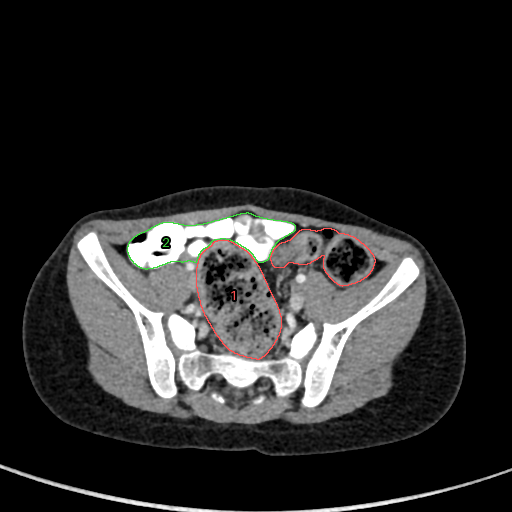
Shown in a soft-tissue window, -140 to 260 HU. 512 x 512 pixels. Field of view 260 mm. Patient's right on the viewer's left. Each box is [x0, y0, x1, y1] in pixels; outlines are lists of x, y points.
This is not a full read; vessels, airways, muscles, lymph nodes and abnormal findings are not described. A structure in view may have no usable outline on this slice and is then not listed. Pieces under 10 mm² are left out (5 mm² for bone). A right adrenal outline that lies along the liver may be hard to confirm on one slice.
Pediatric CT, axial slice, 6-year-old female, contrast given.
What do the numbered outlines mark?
1: large intestine
2: small intestine
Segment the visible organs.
| Label | Position |
|---|---|
| Small intestine | outline 246,212 295,225 295,230 280,239 272,248 268,259 263,262 258,262 247,249 236,242 224,238 213,240 200,252 196,262 171,261 145,269 133,263 128,255 129,241 159,223 195,225 |
| Large intestine | outline 217,240 231,241 251,255 279,309 279,335 259,359 229,350 214,332 200,305 196,287 198,259; outline 323,228 331,228 339,233 353,236 370,250 375,262 366,277 348,285 337,284 323,268 323,255 307,264 289,262 284,267 272,265 270,256 279,243 289,240 301,229 316,231 |
| Skeleton | outline 92,232 97,237 109,266 121,284 146,309 162,314 161,325 165,342 175,364 173,372 175,393 171,397 161,396 151,383 142,337 133,311 96,275 78,248 79,241; outline 173,314 193,326 193,350 207,356 232,356 243,360 286,359 291,356 291,342 294,336 310,323 313,325 315,340 307,353 297,360 301,370 299,384 285,395 277,392 268,377 257,377 247,385 237,386 221,373 210,373 199,388 193,389 180,374 180,358 190,351 179,348 172,339 168,320; outline 405,258 410,258 416,265 417,276 396,297 369,314 354,327 342,348 327,392 316,405 311,407 305,405 302,401 306,390 305,374 308,363 322,339 324,324 342,322 357,313 383,289 |
| Outer skin contour | outline 221,185 280,186 315,192 409,234 426,249 453,294 465,333 465,365 461,384 452,404 437,422 413,437 372,449 312,457 275,457 251,451 171,449 117,441 67,424 43,403 26,368 22,344 23,315 34,279 66,233 80,219 94,212 139,204 181,190 |